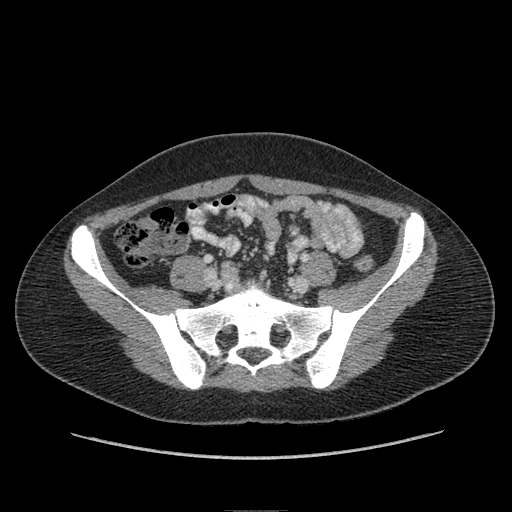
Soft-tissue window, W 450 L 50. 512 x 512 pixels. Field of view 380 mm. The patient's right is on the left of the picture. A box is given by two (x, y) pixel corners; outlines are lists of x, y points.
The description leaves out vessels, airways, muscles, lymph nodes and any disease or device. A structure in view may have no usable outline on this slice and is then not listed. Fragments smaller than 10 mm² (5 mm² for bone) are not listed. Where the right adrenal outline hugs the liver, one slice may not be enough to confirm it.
CT, axial slice, girl aged 15, with intravenous and oral contrast.
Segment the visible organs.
| Label | Position |
|---|---|
| Small bowel | outline (231, 192) (252, 194) (269, 203) (287, 195) (303, 195) (314, 202) (327, 200) (345, 204) (361, 226) (363, 243) (352, 256) (337, 255) (324, 248) (304, 249) (295, 260) (295, 270) (290, 273) (286, 245) (293, 236) (288, 233) (289, 225) (296, 224) (307, 236) (310, 233) (307, 219) (296, 212) (277, 214) (281, 233) (275, 255) (270, 257) (265, 248) (260, 218) (257, 216) (244, 227) (237, 217) (225, 220) (227, 209) (224, 207) (216, 215) (209, 214) (203, 225) (220, 236) (232, 232) (239, 238) (239, 248) (228, 257) (223, 250) (209, 243) (193, 240) (185, 208) (191, 200) (206, 202); (220, 260)-(240, 294); area 43.3 cm² |
| Large bowel | outline (162, 204) (171, 205) (176, 217) (187, 222) (190, 233) (187, 250) (183, 253) (161, 255) (140, 267) (128, 265) (123, 259) (122, 250) (115, 241) (117, 227) (126, 222) (144, 218) (153, 208); (355, 253)-(373, 271); area 19.1 cm² |
| Bone | outline (412, 213) (423, 220) (419, 255) (360, 316) (347, 341) (335, 377) (322, 388) (313, 385) (306, 362) (330, 336) (330, 325) (317, 336) (312, 349) (279, 364) (260, 367) (253, 375) (245, 366) (226, 360) (229, 351) (238, 343) (238, 328) (233, 323) (223, 325) (215, 332) (218, 355) (209, 355) (186, 330) (179, 330) (205, 364) (201, 385) (196, 388) (186, 386) (175, 374) (152, 323) (126, 299) (84, 270) (73, 258) (71, 248) (73, 233) (80, 226) (85, 226) (94, 241) (102, 271) (110, 283) (134, 305) (158, 315) (175, 315) (179, 308) (203, 308) (252, 287) (273, 299) (297, 306) (331, 306) (333, 312) (347, 313) (366, 305) (394, 274) (403, 248) (405, 224) with a hole (273, 323) (281, 324) (292, 334) (281, 353) (269, 344) (268, 332) with a hole (256, 345) (268, 348) (272, 353) (256, 366) (250, 366) (236, 354) (241, 347) |
| Body surface (skin) | outline (243, 132) (293, 134) (336, 146) (419, 194) (460, 228) (485, 266) (494, 301) (491, 334) (482, 353) (468, 369) (445, 385) (402, 405) (356, 419) (313, 425) (241, 423) (198, 426) (163, 423) (121, 409) (55, 378) (34, 362) (18, 335) (14, 304) (22, 272) (51, 228) (79, 204) (150, 157) (189, 140) |